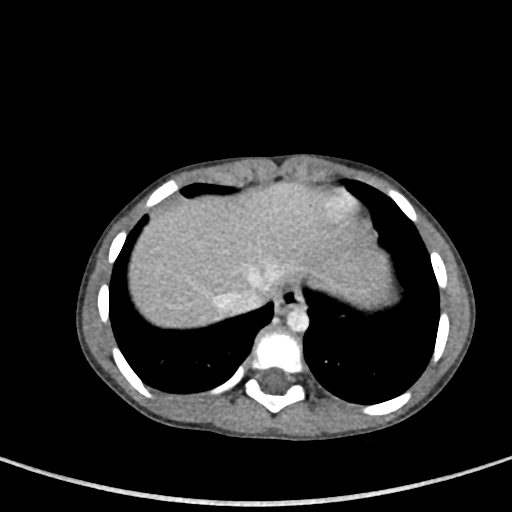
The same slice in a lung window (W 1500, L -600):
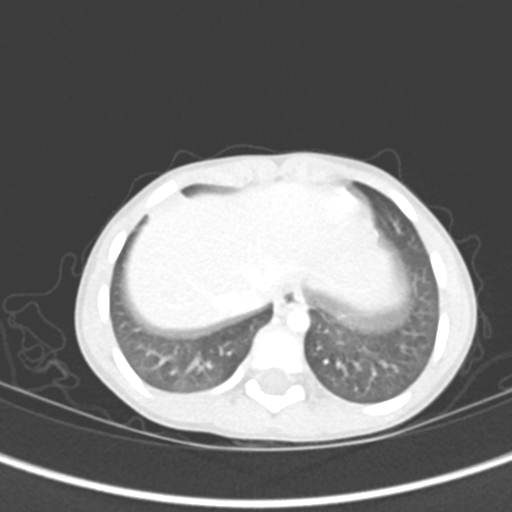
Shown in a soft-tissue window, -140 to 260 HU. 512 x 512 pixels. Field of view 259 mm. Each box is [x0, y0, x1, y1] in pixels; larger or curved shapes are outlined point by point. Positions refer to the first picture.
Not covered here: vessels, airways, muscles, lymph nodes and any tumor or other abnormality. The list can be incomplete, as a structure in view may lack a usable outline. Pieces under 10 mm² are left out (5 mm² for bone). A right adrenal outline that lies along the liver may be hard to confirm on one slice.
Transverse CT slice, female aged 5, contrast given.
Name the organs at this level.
Spinal canal, right lung, left lung, heart, esophagus and liver.
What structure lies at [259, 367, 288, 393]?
Spinal canal.
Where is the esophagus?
At [274, 286, 306, 317].
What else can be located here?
- Right lung: outline 143,220 124,264 124,291 133,315 148,329 170,336 195,336 265,306 272,306 271,318 254,335 244,359 229,377 213,387 189,392 154,387 132,368 118,344 110,318 112,272 126,239; [183, 185, 218, 195]
- Left lung: outline 353,181 385,195 411,222 427,252 437,285 439,314 427,363 406,389 375,403 357,403 336,395 317,379 304,356 304,336 310,327 308,311 313,302 352,328 372,329 386,316 396,314 407,301 409,286 401,264 382,237 367,202 350,188
- Heart: outline 332,186 342,186 366,208 373,226 375,237 373,246 357,247 349,245 328,233 318,224 314,216 314,203 323,190
- Liver: outline 285,180 300,182 316,191 312,203 313,219 330,237 351,248 366,250 377,246 386,253 399,294 398,301 379,309 363,310 321,289 297,282 280,288 253,309 194,328 156,325 140,313 130,295 128,267 134,246 152,218 196,198 241,194
- Bones: [98, 286, 108, 319]; [109, 233, 125, 260]; outline 115,350 117,350 122,355 127,364 140,380 147,392 146,395 138,391 123,375 114,358; [148, 181, 176, 205]; outline 239,369 242,370 242,374 233,385 221,391 216,391 217,388 227,382; outline 251,380 254,380 257,383 260,390 265,394 282,396 292,387 299,386 303,392 303,396 301,399 290,403 277,411 271,411 248,394 246,390 246,385; [255, 333, 300, 371]; outline 404,394 408,395 408,399 400,407 393,411 380,415 372,415 366,412 366,409 370,406 386,402; [390, 191, 415, 218]; [431, 253, 446, 285]; [434, 316, 448, 358]
- Skin surface: outline 285,154 327,155 372,167 403,187 432,215 455,246 473,291 474,327 463,359 444,387 418,411 389,427 356,436 317,441 244,439 174,427 144,415 100,378 86,359 78,338 78,293 86,265 99,238 134,197 172,171 223,158